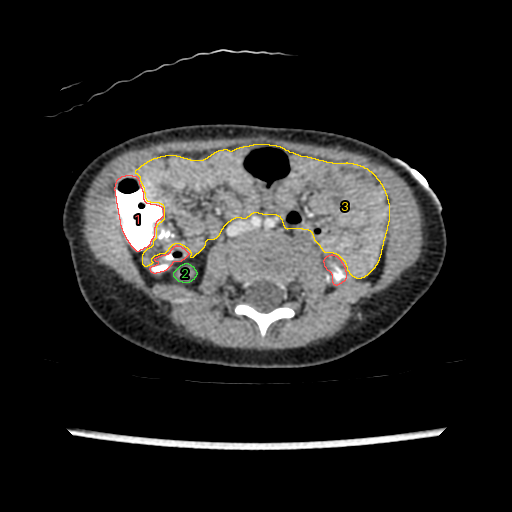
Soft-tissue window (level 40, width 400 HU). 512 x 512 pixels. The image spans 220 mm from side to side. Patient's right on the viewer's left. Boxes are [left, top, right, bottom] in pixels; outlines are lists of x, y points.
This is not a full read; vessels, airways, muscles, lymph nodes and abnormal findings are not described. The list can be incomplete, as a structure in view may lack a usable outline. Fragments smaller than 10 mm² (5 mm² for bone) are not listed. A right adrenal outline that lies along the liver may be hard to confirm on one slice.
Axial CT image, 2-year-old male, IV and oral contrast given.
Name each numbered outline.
1: large bowel
2: right kidney
3: small bowel
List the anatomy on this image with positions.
| Label | Position |
|---|---|
| Large bowel | [114, 175, 163, 251]; outline 176,245 184,248 189,254 181,261 174,261 164,271 156,273 151,272 149,268 158,263 154,260 154,258 167,254; [323, 254, 346, 285] |
| Small bowel | outline 253,144 276,145 301,156 327,162 357,164 376,176 387,195 389,221 379,260 367,275 361,278 352,276 345,262 335,253 324,252 309,230 287,229 279,216 257,212 229,221 219,235 208,239 193,257 186,247 175,243 165,253 155,255 151,264 142,264 142,254 153,244 156,226 164,218 164,207 146,200 135,170 160,156 176,155 202,160 218,150 231,151 |
| Right kidney | [173, 263, 197, 282] |
| Bone | outline 239,305 248,305 256,311 264,314 267,314 278,308 288,307 294,312 294,314 289,318 284,317 273,321 267,327 265,333 262,335 259,326 255,320 245,314 236,313 235,309 |
| Body surface (skin) | outline 200,124 309,129 340,134 370,144 413,168 432,189 443,217 445,252 431,285 380,336 343,357 309,367 254,369 182,361 147,351 116,334 90,308 78,285 63,225 69,193 84,169 110,148 149,132 |